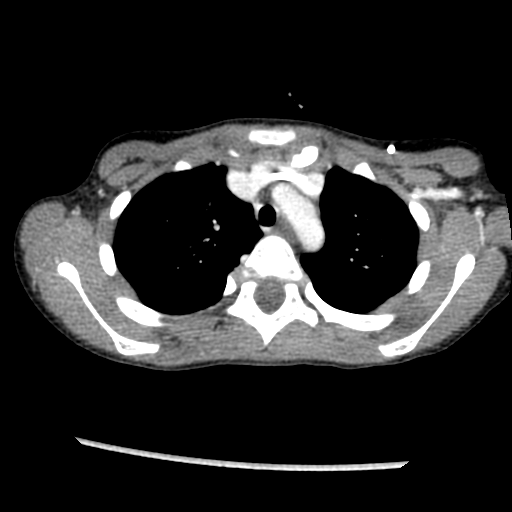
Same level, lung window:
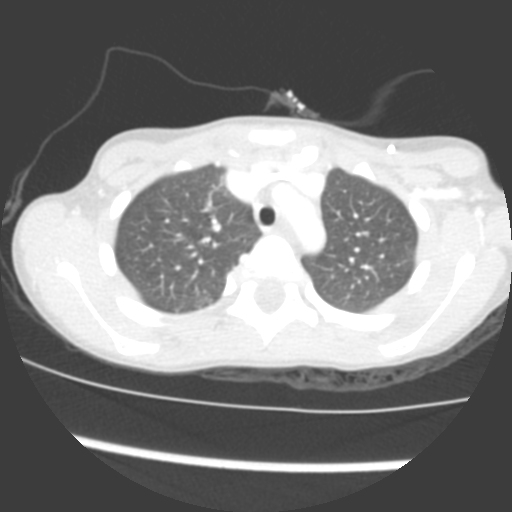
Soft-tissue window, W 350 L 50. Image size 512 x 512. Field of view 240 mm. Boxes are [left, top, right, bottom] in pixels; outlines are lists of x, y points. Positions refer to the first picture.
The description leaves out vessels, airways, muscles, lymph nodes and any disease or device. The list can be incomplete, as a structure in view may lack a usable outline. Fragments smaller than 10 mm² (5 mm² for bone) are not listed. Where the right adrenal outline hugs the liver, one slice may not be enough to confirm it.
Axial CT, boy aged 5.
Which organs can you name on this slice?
Right lung, spinal canal, esophagus and left lung.
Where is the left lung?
Outline 335,167 390,190 403,202 418,232 415,266 407,282 374,308 361,313 346,311 326,302 317,293 301,261 304,255 318,252 325,243 320,197 326,176.
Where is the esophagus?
At [271, 219, 299, 244].
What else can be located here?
Right lung: outline 205,161 224,165 229,189 251,204 249,219 254,246 241,257 227,277 222,296 213,305 182,315 162,313 141,302 122,278 112,248 114,225 132,196 144,184 163,172 186,170
Spinal canal: [256, 278, 284, 311]
Bones: outline 64,261 71,264 76,269 81,287 87,299 98,315 116,333 137,342 156,344 158,346 157,350 154,352 136,354 123,354 118,351 111,336 91,312 75,286 67,278 59,274 57,267 60,263; [99, 244, 115, 275]; [110, 191, 130, 218]; outline 119,297 125,297 136,301 156,312 159,314 157,320 161,324 155,326 144,325 128,317 120,309 117,303 117,299; [175, 161, 189, 169]; [224, 276, 236, 294]; outline 248,281 255,282 253,299 259,309 265,314 272,314 282,305 286,297 286,284 295,284 302,302 315,312 317,322 311,325 303,320 294,319 276,332 267,343 264,343 261,334 252,325 243,318 228,312 228,309 235,303 242,284; [230, 149, 236, 155]; [245, 236, 302, 280]; [249, 131, 294, 144]; [291, 146, 317, 167]; outline 309,282 315,293 325,303 337,310 359,315 390,314 393,317 387,325 377,330 357,330 337,322 326,321 319,310 306,297 305,288; [354, 162, 374, 179]; outline 466,254 471,254 474,258 473,269 456,290 442,311 429,325 414,347 404,353 390,356 384,355 379,349 379,346 390,344 411,335 431,318 448,295 453,284 457,263 460,258; [409, 201, 429, 230]; [409, 261, 429, 293]
Skin surface: outline 240,117 298,118 375,138 452,138 470,144 482,156 492,180 510,208 510,294 447,348 410,361 368,368 222,365 180,371 153,370 100,357 59,332 31,301 15,266 14,237 29,207 78,184 103,147 122,134 145,129 190,128